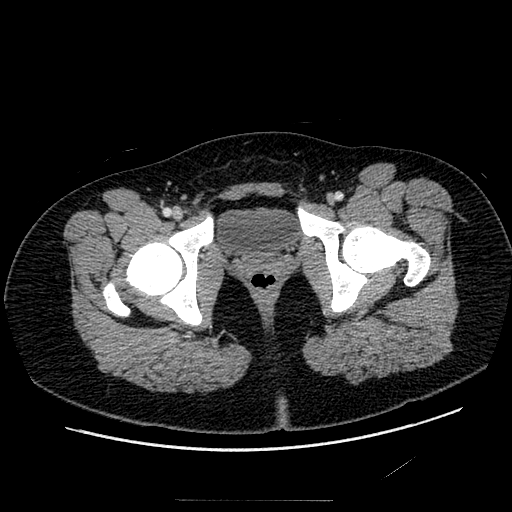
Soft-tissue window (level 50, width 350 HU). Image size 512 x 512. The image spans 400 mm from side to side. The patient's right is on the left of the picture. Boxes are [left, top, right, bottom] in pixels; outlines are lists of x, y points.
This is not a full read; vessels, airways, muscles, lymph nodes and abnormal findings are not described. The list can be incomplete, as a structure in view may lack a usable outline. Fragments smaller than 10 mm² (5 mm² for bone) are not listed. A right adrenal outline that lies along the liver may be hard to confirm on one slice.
Transverse CT slice, female, 16 years old, with intravenous and oral contrast.
Structures:
| Structure | Location |
|---|---|
| Right femoral head | outline 109,284 113,286 121,302 128,308 130,312 128,315 119,315 112,312 107,307 103,292; [127, 243, 181, 295] |
| Urinary bladder | outline 242,209 271,209 287,212 296,217 300,227 299,236 292,243 270,255 242,254 226,250 218,241 217,220 225,212 |
| Rectum | [248, 270, 278, 291] |
| Left proximal femur | outline 362,227 372,227 390,237 420,246 429,255 430,259 429,267 421,280 412,286 404,282 408,268 406,258 398,259 390,266 373,272 364,272 351,267 344,257 344,242 351,232 |
| Other bones | outline 207,217 210,217 212,220 212,240 199,248 196,261 198,272 196,274 196,302 202,320 198,324 190,324 179,317 168,305 161,302 163,296 179,284 187,273 186,263 182,255 169,243 169,239 176,233 201,223; outline 300,208 308,213 336,222 343,228 337,234 337,259 341,263 361,272 367,279 360,288 354,302 344,310 336,312 331,307 333,290 325,259 325,246 318,236 308,236 303,232 298,214 |
| Skin surface | outline 269,130 298,132 344,146 383,146 421,152 447,162 475,182 495,210 511,243 509,296 493,349 482,370 431,397 366,421 320,431 274,431 235,437 196,435 133,425 87,411 41,389 20,354 4,302 10,267 20,244 37,219 68,193 104,176 158,162 214,138 |